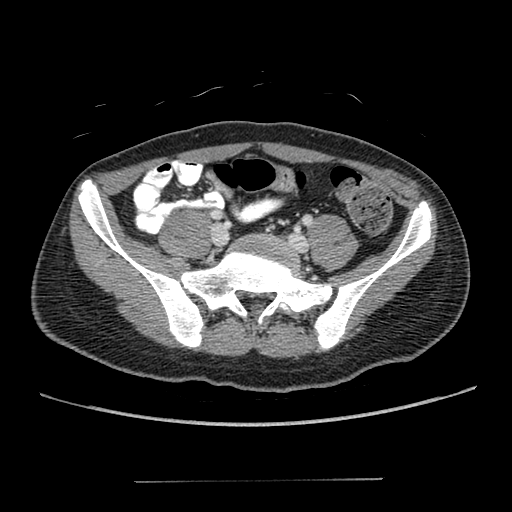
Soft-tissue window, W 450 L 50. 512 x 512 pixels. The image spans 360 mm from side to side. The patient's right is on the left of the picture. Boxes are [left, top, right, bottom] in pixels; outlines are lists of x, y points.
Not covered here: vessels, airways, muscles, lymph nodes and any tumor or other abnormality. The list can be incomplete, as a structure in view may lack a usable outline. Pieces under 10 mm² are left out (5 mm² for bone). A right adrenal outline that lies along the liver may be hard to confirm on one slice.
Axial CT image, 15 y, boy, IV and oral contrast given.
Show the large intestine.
Outline 241,156 261,156 277,164 290,166 301,171 306,176 303,190 298,193 282,193 269,189 251,193 231,191 225,188 217,180 213,171 214,166 218,162 229,162; outline 334,164 355,168 382,186 390,194 393,213 391,222 386,229 378,233 368,234 355,227 346,206 337,197 329,181 328,169; about 28.0 cm² on this slice.
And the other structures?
Small intestine: outline 171,160 198,163 203,166 203,169 199,180 193,185 180,184 173,176 161,194 160,200 162,202 176,201 181,198 196,199 206,191 215,191 223,197 224,206 222,208 212,206 172,208 167,212 158,231 155,234 150,234 134,225 136,208 133,192 149,168; outline 263,197 278,197 288,201 289,203 281,206 263,217 248,223 241,223 230,211 229,207 236,202 240,202 243,206; about 20.9 cm² on this slice
Skeleton: outline 87,180 97,190 120,247 148,270 179,281 185,272 213,268 226,255 236,252 276,262 307,283 326,284 331,288 331,294 326,300 300,311 278,306 260,320 262,312 276,297 273,291 236,290 235,296 246,312 241,315 226,305 211,309 201,296 186,290 186,295 197,307 202,326 199,344 194,347 185,345 171,332 162,302 145,276 112,249 87,220 78,198 81,186; outline 421,202 428,206 431,214 429,238 408,255 388,267 369,285 353,307 344,331 337,342 330,347 323,347 318,341 318,332 315,327 318,318 332,306 341,286 376,272 396,252 406,233 412,214
Outer skin contour: outline 228,120 291,122 346,134 378,146 425,173 447,198 467,247 469,290 465,306 453,327 429,349 409,361 375,367 332,387 287,393 250,392 202,381 170,383 128,375 50,339 40,329 32,313 31,284 48,229 76,177 94,162 157,136